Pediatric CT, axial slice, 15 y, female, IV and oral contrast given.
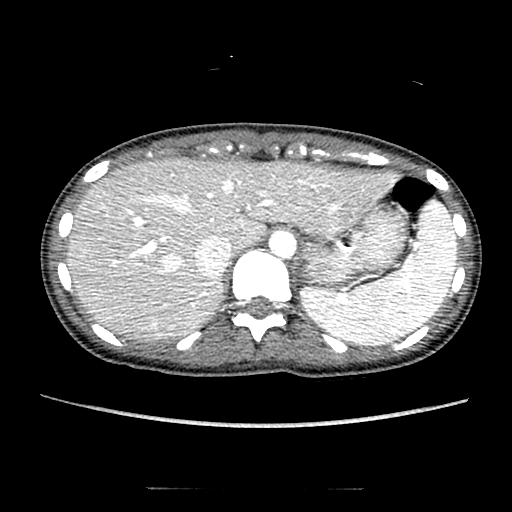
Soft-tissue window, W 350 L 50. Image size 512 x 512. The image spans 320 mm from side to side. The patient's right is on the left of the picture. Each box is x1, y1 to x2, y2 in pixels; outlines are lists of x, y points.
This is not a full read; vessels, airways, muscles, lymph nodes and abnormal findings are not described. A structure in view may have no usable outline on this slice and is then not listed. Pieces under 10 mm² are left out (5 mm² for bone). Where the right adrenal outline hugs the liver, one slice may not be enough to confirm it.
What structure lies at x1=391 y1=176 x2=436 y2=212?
Large intestine.
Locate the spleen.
Outline [429, 199, 436, 199, 445, 206, 456, 236, 453, 277, 434, 314, 415, 330, 383, 345, 354, 343, 317, 325, 304, 309, 299, 291, 317, 286, 346, 293, 400, 269, 413, 249, 418, 215]; about 40.9 cm² on this slice.
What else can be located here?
Liver: outline [170, 157, 246, 162, 286, 160, 348, 170, 398, 171, 401, 176, 360, 217, 335, 235, 327, 236, 292, 224, 269, 222, 261, 238, 242, 246, 229, 263, 222, 279, 219, 305, 206, 323, 178, 339, 131, 341, 99, 323, 79, 300, 68, 266, 72, 225, 81, 200, 101, 178, 125, 166]; about 138.3 cm² on this slice
Spinal canal: x1=246 y1=295 x2=273 y2=319
Stomach: outline [380, 202, 398, 205, 409, 222, 407, 244, 392, 265, 344, 289, 311, 283, 300, 277, 302, 233, 323, 238, 336, 237]; about 23.7 cm² on this slice
Skeleton: x1=58 y1=264 x2=70 y2=288; x1=59 y1=213 x2=72 y2=236; x1=84 y1=162 x2=107 y2=181; outline [95, 324, 101, 326, 110, 332, 117, 339, 119, 344, 115, 345, 101, 338, 92, 327]; x1=177 y1=332 x2=199 y2=349; x1=233 y1=250 x2=290 y2=302; outline [238, 314, 248, 314, 256, 319, 263, 319, 272, 314, 279, 314, 285, 322, 282, 325, 269, 327, 263, 333, 261, 338, 259, 340, 256, 340, 248, 327, 244, 325, 237, 325, 234, 322, 234, 318]; x1=300 y1=146 x2=305 y2=153; x1=315 y1=150 x2=323 y2=154; x1=324 y1=335 x2=346 y2=352; x1=352 y1=153 x2=386 y2=163; outline [424, 326, 427, 328, 427, 331, 418, 341, 401, 349, 395, 348, 397, 344, 401, 343, 411, 334]; x1=426 y1=170 x2=447 y2=189; x1=452 y1=268 x2=464 y2=291; x1=453 y1=214 x2=465 y2=235
Outer skin contour: outline [221, 122, 305, 124, 358, 132, 407, 148, 438, 166, 467, 201, 481, 244, 477, 291, 469, 312, 454, 335, 433, 354, 416, 363, 381, 373, 343, 377, 301, 377, 287, 373, 184, 377, 109, 363, 80, 345, 58, 319, 42, 279, 42, 234, 57, 197, 86, 163, 122, 142, 167, 128]